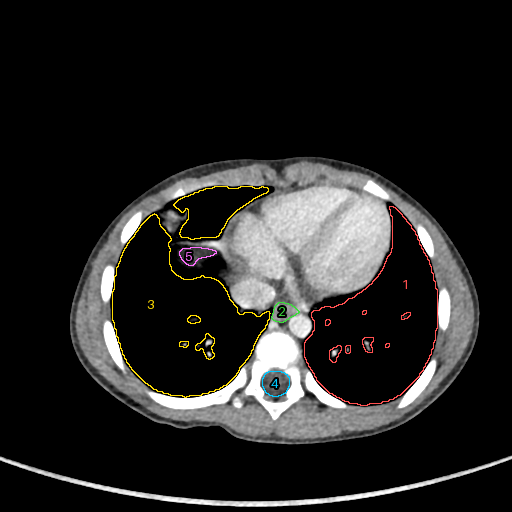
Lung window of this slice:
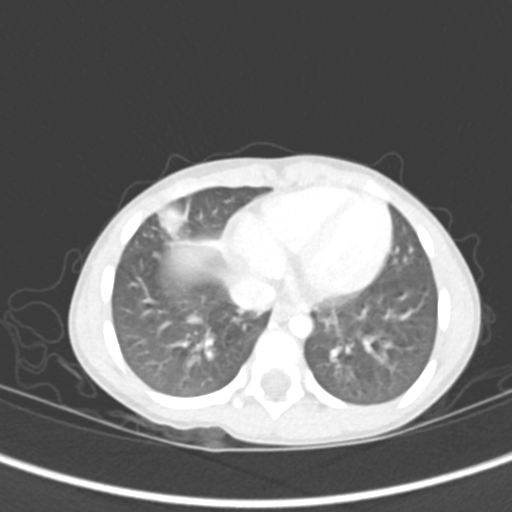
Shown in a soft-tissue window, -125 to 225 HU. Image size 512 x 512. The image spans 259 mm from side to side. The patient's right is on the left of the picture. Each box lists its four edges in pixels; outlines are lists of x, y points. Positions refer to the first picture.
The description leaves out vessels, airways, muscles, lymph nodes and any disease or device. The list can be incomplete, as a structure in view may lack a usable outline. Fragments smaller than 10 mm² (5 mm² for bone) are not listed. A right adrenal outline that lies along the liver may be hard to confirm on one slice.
Pediatric CT, axial slice, 5-year-old female, with contrast.
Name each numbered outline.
1: left lung
2: esophagus
3: right lung
4: spinal canal
5: liver
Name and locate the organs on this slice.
Spinal canal: left=262, top=371, right=289, bottom=396. Right lung at outline (154, 213) (171, 238) (168, 243) (169, 263) (177, 275) (184, 279) (203, 275) (218, 280) (240, 314) (252, 312) (259, 316) (266, 311) (270, 313) (265, 328) (236, 375) (219, 389) (201, 395) (184, 397) (153, 389) (126, 362) (116, 336) (112, 320) (116, 267) (129, 240) with a hole (207, 333) (214, 339) (211, 346) (214, 355) (209, 359) (202, 348) (195, 348); outline (214, 186) (227, 186) (229, 188) (240, 186) (258, 188) (263, 186) (267, 187) (268, 191) (238, 209) (227, 220) (218, 236) (194, 239) (181, 237) (179, 232) (188, 218) (188, 210) (186, 208) (181, 212) (173, 204) (184, 196). Left lung at outline (389, 206) (395, 207) (411, 225) (429, 260) (437, 289) (437, 328) (431, 354) (419, 376) (393, 399) (360, 405) (336, 397) (316, 380) (304, 357) (304, 342) (314, 329) (313, 310) (343, 303) (370, 284) (382, 269) (392, 247) with a hole (365, 337) (373, 338) (371, 352) (363, 346) with a hole (338, 345) (341, 349) (333, 362) (329, 351). Heart at outline (305, 185) (359, 190) (377, 196) (385, 203) (390, 238) (377, 270) (365, 286) (322, 297) (304, 307) (283, 299) (264, 309) (238, 305) (230, 291) (230, 271) (220, 245) (228, 222) (239, 211) (268, 194). Esophagus: left=271, top=302, right=299, bottom=322. The liver is at left=179, top=247, right=216, bottom=265. The skeleton is at left=101, top=267, right=113, bottom=299; outline (106, 323) (109, 323) (113, 329) (121, 356) (121, 365) (117, 364) (112, 358) (106, 345) (104, 338) (104, 326); left=122, top=214, right=141, bottom=241; outline (242, 370) (245, 372) (245, 383) (234, 390) (228, 399) (222, 403) (215, 403) (211, 405) (190, 409) (177, 409) (168, 407) (157, 402) (151, 395) (155, 393) (175, 398) (195, 398) (204, 396) (207, 394) (214, 393) (230, 384); outline (274, 332) (287, 335) (295, 344) (297, 354) (290, 364) (298, 371) (303, 390) (302, 395) (275, 418) (271, 416) (255, 396) (246, 391) (247, 384) (252, 376) (252, 367) (257, 359) (257, 347) (263, 337) with a hole (271, 367) (280, 367) (291, 377) (292, 381) (287, 392) (287, 398) (283, 402) (268, 402) (263, 398) (263, 391) (259, 384) (260, 378); outline (308, 374) (325, 392) (340, 401) (343, 405) (341, 407) (334, 407) (321, 401) (306, 386) (306, 376); left=365, top=181, right=386, bottom=197; outline (431, 362) (434, 363) (435, 367) (430, 380) (412, 401) (402, 406) (400, 404) (402, 399); left=418, top=228, right=433, bottom=254; left=438, top=291, right=449, bottom=328. The outer skin contour is at outline (298, 156) (332, 158) (376, 172) (419, 203) (448, 235) (471, 276) (479, 308) (473, 348) (452, 383) (425, 409) (392, 429) (325, 445) (258, 443) (210, 427) (174, 427) (138, 413) (105, 390) (87, 372) (76, 354) (70, 334) (70, 312) (82, 270) (110, 223) (148, 189) (183, 170) (224, 160).